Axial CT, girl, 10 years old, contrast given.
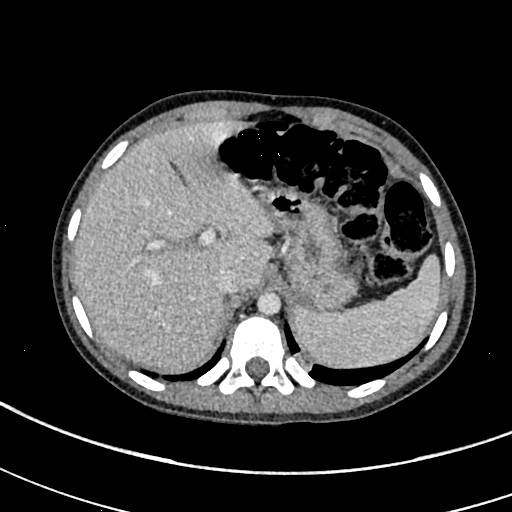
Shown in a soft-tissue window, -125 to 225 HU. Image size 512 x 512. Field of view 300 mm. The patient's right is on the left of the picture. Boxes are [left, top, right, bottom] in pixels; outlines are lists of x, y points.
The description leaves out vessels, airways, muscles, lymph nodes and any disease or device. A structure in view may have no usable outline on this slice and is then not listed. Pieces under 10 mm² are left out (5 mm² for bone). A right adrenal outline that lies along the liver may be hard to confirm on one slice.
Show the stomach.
Outline 275,186 294,190 318,203 327,212 339,244 341,264 358,285 356,295 346,305 338,308 318,307 293,283 285,264 288,250 286,234 259,196.
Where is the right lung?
Outline 216,356 217,357 215,362 204,373 191,378 182,377 201,368.
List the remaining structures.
Liver: outline 238,120 250,123 219,142 214,151 215,159 254,197 272,221 273,231 266,237 271,253 254,283 235,293 225,294 211,350 200,363 172,373 147,369 121,357 101,339 80,300 74,258 84,211 107,171 147,136 177,126
Right adrenal gland: outline 228,296 231,302 231,306 221,329 215,338
Large intestine: outline 261,120 307,122 363,140 379,148 395,172 419,188 431,217 434,242 415,263 408,279 383,286 363,285 344,265 343,237 338,228 345,215 337,207 321,196 310,196 286,185 243,181 218,161 216,150 223,140
Spinal canal: [246, 357, 269, 379]
Left lung: [287, 332, 297, 351]; outline 401,359 405,359 398,367 396,367 392,371 380,377 374,377 368,381 364,381 362,383 350,383 348,385 339,385 336,383 328,383 325,381 321,381 311,375 312,369 315,366 322,366 330,370 361,370 363,368 375,368 377,366 384,366
Spleen: outline 431,252 435,252 440,265 437,306 429,326 408,351 384,363 345,368 322,365 309,354 294,327 292,312 295,302 329,312 383,299 408,286
Skeleton: [68, 210, 80, 239]; outline 74,297 76,297 79,300 86,315 91,331 90,336 82,327 76,315 72,300; outline 121,142 127,143 120,156 107,167 102,167 103,161 107,155; outline 131,371 136,371 162,384 164,387 163,389 152,390 143,386 135,381 129,375; outline 222,358 227,359 227,368 211,383 207,385 199,384 198,379 212,369; outline 253,317 268,320 279,332 283,349 281,367 293,386 293,389 287,394 282,393 273,385 262,384 261,382 269,373 270,368 269,362 259,355 254,355 245,362 244,370 253,381 251,385 240,386 231,393 223,393 220,390 220,384 232,369 230,351 236,329 242,322; outline 289,358 293,358 298,365 313,380 314,383 311,387 303,386 286,369 286,361; outline 375,380 382,380 384,382 379,389 361,397 353,397 348,394 348,392 351,390; outline 421,174 425,175 431,181 436,189 439,196 439,205 436,205 429,198 424,190 420,178; outline 443,312 446,314 446,321 443,329 435,342 430,347 426,348 426,345 428,343 431,332 437,319; [445, 243, 454, 275]
Outer skin contour: outline 195,90 241,90 345,100 389,117 420,144 439,170 459,208 475,266 475,299 467,334 456,356 436,378 393,405 350,423 237,425 151,409 112,385 86,362 68,336 54,295 52,245 62,206 86,163 116,128 157,100